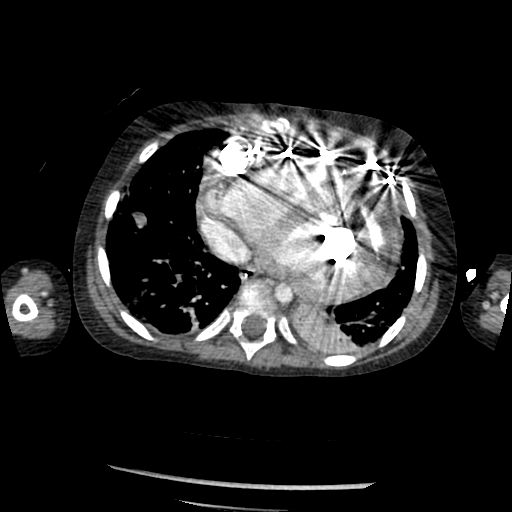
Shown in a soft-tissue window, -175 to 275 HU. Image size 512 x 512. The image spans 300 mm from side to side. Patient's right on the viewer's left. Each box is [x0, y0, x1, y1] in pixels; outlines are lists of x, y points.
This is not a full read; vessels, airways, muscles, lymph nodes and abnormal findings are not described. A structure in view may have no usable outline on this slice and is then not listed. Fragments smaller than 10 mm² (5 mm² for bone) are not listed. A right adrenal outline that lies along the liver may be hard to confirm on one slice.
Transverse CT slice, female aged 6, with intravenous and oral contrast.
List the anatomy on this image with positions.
| Organ or tissue | Where |
|---|---|
| Right lung | outline 200,128 219,128 227,136 203,159 195,201 197,230 212,254 238,269 240,284 229,303 209,324 203,327 195,324 185,332 169,334 134,316 116,293 108,259 108,227 124,188 141,165 174,136 |
| Heart | outline 305,159 331,160 356,167 381,180 392,193 403,224 403,250 395,275 381,288 342,303 314,301 196,214 197,199 204,189 260,168 |
| Esophagus | [241, 264, 262, 281] |
| Spinal canal | [242, 315, 264, 336] |
| Left lung | outline 405,221 410,222 415,230 418,250 411,296 400,315 377,339 364,344 357,343 344,332 336,319 335,310 342,304 383,288 392,279 400,260 |
| Bones | [12, 294, 38, 321]; [98, 248, 109, 284]; [105, 191, 119, 217]; outline 123,311 139,322 146,329 152,339 148,339 140,335 131,328 125,322 121,315; [139, 143, 157, 161]; outline 225,310 229,314 229,320 213,337 201,340 199,338 200,334 208,326 210,326; outline 254,282 266,287 272,292 274,305 269,310 270,316 274,318 275,337 272,341 257,349 248,359 241,342 261,342 266,331 266,324 268,322 267,318 256,309 243,318 240,325 240,335 236,337 230,331 230,328 234,322 234,312 248,308 248,306 243,302 242,294 246,286 249,287; [265, 118, 287, 134]; [279, 318, 295, 343]; [325, 355, 355, 366]; outline 402,316 405,320 401,329 387,343 381,346 380,342 384,334; [401, 178, 415, 216]; [415, 255, 426, 291]; [500, 296, 508, 312] |
| Skin surface | outline 182,100 274,102 338,110 382,120 408,134 429,159 443,189 457,251 457,266 453,271 453,306 429,343 404,361 345,377 272,377 170,360 137,359 107,349 78,323 72,325 52,349 38,355 25,353 14,338 1,300 1,273 13,264 31,258 66,268 72,259 76,228 86,195 118,137 145,112; outline 506,254 511,257 510,305 503,316 497,336 492,341 485,343 479,341 466,328 460,316 460,304 471,296 477,284 488,273 497,258 |